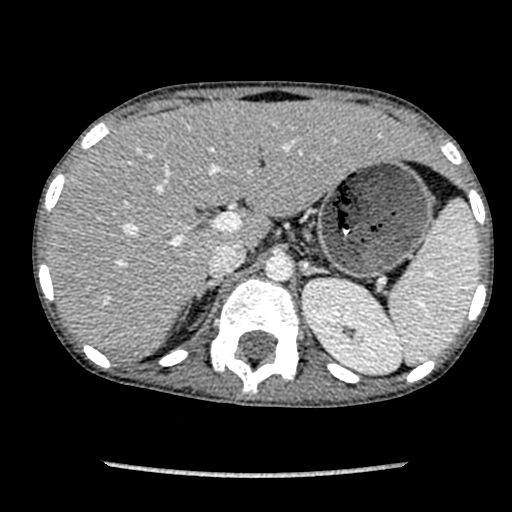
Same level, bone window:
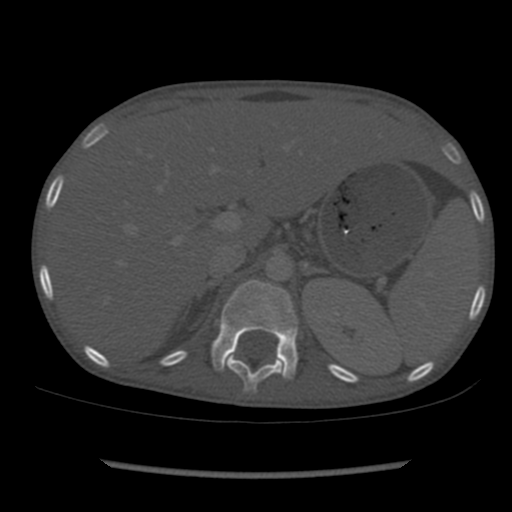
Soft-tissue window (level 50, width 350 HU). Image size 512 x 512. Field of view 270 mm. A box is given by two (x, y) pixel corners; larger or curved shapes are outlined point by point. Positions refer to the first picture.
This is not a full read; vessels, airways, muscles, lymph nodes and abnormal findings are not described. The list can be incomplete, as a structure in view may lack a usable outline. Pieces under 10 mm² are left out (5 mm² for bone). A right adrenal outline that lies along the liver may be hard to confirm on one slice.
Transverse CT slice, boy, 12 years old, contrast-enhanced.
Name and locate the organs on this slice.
| Structure | Location |
|---|---|
| Spinal canal | outline (252, 332) (263, 332) (271, 338) (271, 351) (264, 357) (257, 359) (248, 357) (242, 349) (242, 341) (244, 337) |
| Liver | outline (219, 100) (254, 103) (335, 100) (375, 108) (427, 137) (461, 177) (463, 186) (414, 161) (388, 157) (359, 161) (343, 171) (306, 207) (289, 215) (273, 217) (268, 232) (260, 241) (248, 244) (229, 240) (215, 248) (207, 259) (204, 279) (175, 308) (167, 335) (158, 348) (131, 360) (107, 355) (79, 338) (66, 324) (58, 308) (48, 268) (45, 233) (64, 182) (82, 156) (125, 123) (141, 116) |
| Spleen | outline (457, 196) (465, 201) (475, 222) (479, 256) (477, 281) (463, 321) (452, 340) (431, 359) (407, 365) (402, 340) (388, 311) (388, 296) (444, 207) |
| Stomach | outline (380, 160) (400, 162) (417, 173) (429, 194) (430, 220) (419, 245) (398, 264) (373, 276) (349, 275) (335, 268) (324, 254) (317, 232) (318, 214) (328, 192) (344, 175) (360, 165) |
| Pancreas | outline (303, 228) (305, 228) (311, 235) (321, 251) (323, 258) (318, 256) (308, 244) (303, 234) |
| Right adrenal gland | outline (210, 279) (215, 280) (210, 308) (203, 321) (197, 327) (189, 331) (188, 329) (191, 324) (204, 309) (208, 299) (209, 291) (208, 290) (199, 300) (196, 299) (196, 296) (203, 285) |
| Left adrenal gland | (297, 260)-(330, 275) |
| Left kidney | outline (320, 277) (336, 277) (358, 284) (379, 304) (401, 344) (401, 362) (394, 371) (385, 375) (361, 373) (341, 364) (320, 343) (309, 328) (301, 306) (304, 286) (309, 280) |
| Bones | (39, 265)-(53, 299); outline (59, 175) (63, 177) (63, 184) (55, 204) (48, 209) (45, 204) (46, 194) (50, 184); (82, 123)-(108, 148); (84, 345)-(109, 367); (160, 349)-(187, 365); outline (249, 280) (268, 282) (285, 290) (290, 296) (297, 320) (297, 362) (294, 373) (291, 378) (272, 373) (256, 384) (255, 391) (245, 391) (242, 378) (226, 365) (222, 370) (216, 369) (211, 354) (212, 343) (220, 330) (219, 321) (224, 305) (233, 292) with a hole (253, 329) (263, 329) (278, 339) (274, 362) (265, 364) (253, 373) (246, 364) (233, 356) (238, 338) (245, 331); (328, 363)-(358, 382); (407, 361)-(433, 381); (442, 143)-(460, 163); outline (479, 285) (482, 285) (485, 290) (483, 305) (479, 313) (473, 319) (470, 319) (468, 317) (468, 314) (471, 302) (475, 291); (469, 190)-(484, 222) |
| Skin surface | outline (227, 80) (325, 82) (387, 92) (423, 110) (461, 147) (489, 206) (493, 228) (493, 282) (487, 309) (477, 330) (458, 359) (438, 379) (402, 397) (365, 405) (251, 407) (203, 401) (110, 381) (84, 368) (60, 342) (40, 303) (32, 268) (34, 219) (49, 174) (77, 137) (93, 121) (119, 104) (164, 86) |